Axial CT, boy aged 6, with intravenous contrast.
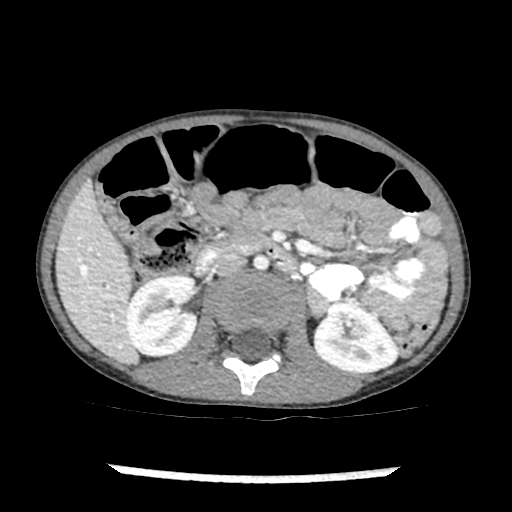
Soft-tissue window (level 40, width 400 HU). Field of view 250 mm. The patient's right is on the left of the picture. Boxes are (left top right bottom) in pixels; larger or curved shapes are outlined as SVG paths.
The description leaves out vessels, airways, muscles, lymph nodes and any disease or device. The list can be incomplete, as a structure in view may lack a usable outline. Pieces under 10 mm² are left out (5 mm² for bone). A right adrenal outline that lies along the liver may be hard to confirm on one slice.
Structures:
[{"structure": "spinal canal", "location": ["(233 329 270 361)"]},
{"structure": "liver", "location": ["outline M88 178L99 214L123 248L129 264L131 287L125 311V330L139 357V362L134 365L117 361L91 344L71 321L58 291L56 254L60 232L70 205Z"]},
{"structure": "pancreas", "location": ["(233 233 260 241)"]},
{"structure": "duodenum", "location": ["outline M261 239L269 240L287 251L296 260V267L287 271H282L263 252L247 256L232 251H225L216 257L209 271L205 275H194L193 267L196 257L202 247L208 242L224 241L233 243H252Z"]},
{"structure": "small intestine", "location": ["outline M401 167H406L414 175L428 195L441 223L438 237L448 256V283L443 307L403 330L390 328L352 292L344 293L315 319L308 308L305 282L298 267L305 261L317 266L335 261L342 255L341 249L328 247L286 229L232 234L219 225L207 223L189 197L190 190L201 183L209 184L217 199L235 192L254 197L281 187L302 190L315 185L376 196Z"]},
{"structure": "large intestine", "location": ["outline M258 121L277 122L299 129L309 137L312 146L315 136L321 133L348 138L391 156L398 165L372 195L332 188L315 178L305 186L237 190L217 197L214 187L201 170L192 184L171 183L169 191L175 202V213L192 221L204 239L188 273L157 275L135 287L130 251L106 222L96 198L94 179L101 165L124 143L158 130L202 123H216L225 130Z", "outline M432 314H437L439 317L426 341L422 345H417L409 356L401 358L400 350L394 339V335L409 330L420 321Z"]},
{"structure": "right kidney", "location": ["outline M166 276H181L195 281L188 297L176 306L179 313L189 312L195 317V326L188 341L180 349L167 355H147L140 352L130 339L127 312L139 288L152 280Z"]},
{"structure": "left kidney", "location": ["outline M336 303L356 306L382 325L396 347V358L392 363L376 371L354 372L335 367L320 356L314 345L315 331L327 315L330 306Z"]},
{"structure": "bones", "location": ["outline M274 355L279 356V360L276 362L278 368L273 372H269L263 375L256 382L251 394L242 393L239 378L231 369L225 367L223 364L226 358L235 357L249 366H254L265 360L272 359Z"]},
{"structure": "skin surface", "location": ["outline M224 109L303 112L355 124L409 156L442 186L455 207L465 236L470 266L469 296L454 334L418 373L387 391L338 407L284 410L190 405L158 399L110 379L85 363L62 339L40 295L36 251L46 211L63 180L97 148L151 123L183 114Z"]}]